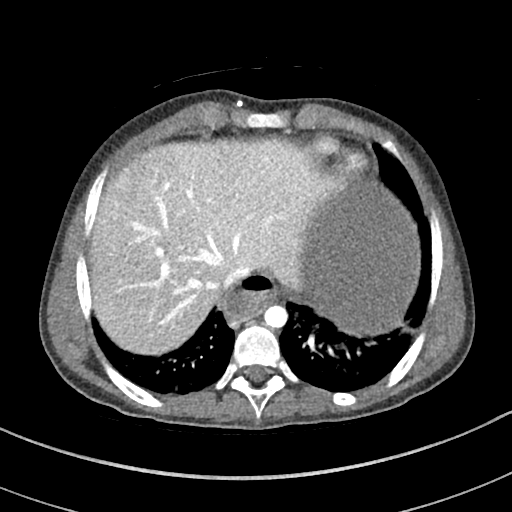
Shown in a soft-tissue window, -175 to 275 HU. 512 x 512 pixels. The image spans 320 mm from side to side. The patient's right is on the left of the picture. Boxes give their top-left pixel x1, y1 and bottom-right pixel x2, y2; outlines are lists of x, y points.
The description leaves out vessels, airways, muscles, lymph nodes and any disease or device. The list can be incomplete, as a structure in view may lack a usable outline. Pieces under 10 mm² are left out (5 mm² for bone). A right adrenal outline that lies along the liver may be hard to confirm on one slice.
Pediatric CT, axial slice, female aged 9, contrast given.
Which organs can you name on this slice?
Liver, right lung, gallbladder, esophagus, spinal canal, left lung, stomach and heart.
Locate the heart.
At x1=309 y1=134 x2=370 y2=178.
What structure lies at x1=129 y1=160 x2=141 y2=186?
Gallbladder.
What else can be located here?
Liver: outline [206, 141, 296, 142, 306, 149, 316, 169, 346, 183, 317, 206, 305, 226, 301, 289, 286, 286, 266, 267, 238, 266, 225, 277, 209, 311, 183, 342, 160, 354, 131, 351, 110, 338, 94, 306, 89, 252, 100, 206, 111, 181, 124, 167, 128, 167, 128, 184, 132, 188, 140, 185, 143, 157, 150, 150, 169, 144]
Right lung: outline [211, 314, 214, 318, 219, 314, 221, 322, 233, 331, 231, 354, 225, 369, 214, 381, 199, 388, 189, 381, 189, 389, 185, 393, 180, 391, 179, 383, 174, 383, 163, 393, 141, 385, 125, 375, 107, 357, 95, 331, 98, 328, 116, 348, 129, 353, 132, 359, 135, 356, 162, 358, 160, 364, 173, 365, 179, 362, 183, 368, 188, 362, 194, 370, 199, 359, 197, 357, 191, 359, 186, 355, 179, 359, 170, 354, 179, 350, 194, 336]
Esophagus: x1=223 y1=272 x2=276 y2=317
Spinal canal: x1=249 y1=365 x2=265 y2=382
Left lung: outline [291, 305, 295, 309, 307, 309, 316, 318, 332, 324, 336, 332, 357, 341, 351, 345, 347, 343, 348, 338, 345, 337, 338, 343, 329, 343, 325, 340, 317, 342, 316, 335, 320, 332, 321, 323, 316, 321, 309, 326, 307, 338, 300, 346, 303, 350, 307, 350, 311, 360, 315, 355, 321, 358, 328, 356, 335, 361, 335, 368, 337, 369, 341, 366, 340, 360, 343, 357, 351, 361, 352, 354, 354, 353, 358, 358, 361, 358, 364, 353, 364, 347, 379, 346, 383, 341, 389, 342, 394, 337, 400, 338, 402, 336, 407, 338, 406, 349, 399, 360, 384, 375, 372, 383, 365, 383, 362, 387, 348, 391, 333, 391, 325, 387, 319, 387, 301, 379, 292, 370, 282, 352, 280, 337, 289, 320, 294, 322, 291, 328, 292, 333, 297, 328, 302, 327, 297, 321, 300, 317, 300, 312, 292, 308]; outline [377, 146, 396, 160, 407, 173, 421, 205, 421, 215, 425, 219, 429, 229, 429, 249, 431, 254, 429, 293, 425, 302, 423, 316, 415, 325, 412, 324, 414, 317, 409, 316, 409, 310, 418, 291, 422, 275, 422, 239, 418, 229, 418, 221, 412, 211, 402, 198, 382, 179, 380, 162, 375, 151]
Stomach: outline [364, 180, 380, 184, 403, 205, 414, 224, 420, 251, 417, 281, 403, 313, 390, 326, 368, 334, 348, 331, 313, 308, 303, 296, 304, 246, 314, 214, 347, 185]
Bones: x1=76 y1=257 x2=91 y2=317; outline [104, 172, 105, 175, 102, 177, 103, 182, 101, 185, 101, 191, 95, 213, 95, 218, 89, 232, 86, 234, 86, 223, 84, 219, 88, 197, 96, 180]; outline [107, 365, 123, 378, 147, 392, 161, 405, 153, 407, 141, 404, 125, 394, 109, 376, 106, 368]; x1=216 y1=364 x2=236 y2=388; outline [276, 375, 281, 378, 284, 384, 281, 388, 275, 391, 267, 399, 258, 417, 248, 397, 243, 392, 232, 387, 231, 385, 237, 377, 241, 376, 248, 383, 248, 386, 250, 388, 259, 390, 265, 388, 268, 384, 267, 383]; x1=234 y1=325 x2=279 y2=366; x1=248 y1=114 x2=281 y2=126; x1=279 y1=362 x2=296 y2=381; x1=333 y1=393 x2=355 y2=405; x1=384 y1=141 x2=397 y2=154; outline [422, 334, 423, 341, 421, 347, 410, 368, 397, 382, 389, 386, 388, 384, 392, 371, 415, 341]; x1=431 y1=217 x2=442 y2=303
Skin surface: outline [208, 89, 225, 89, 266, 99, 333, 98, 352, 102, 393, 120, 422, 146, 437, 169, 449, 198, 468, 261, 475, 308, 475, 326, 469, 350, 443, 382, 399, 407, 358, 421, 232, 430, 169, 425, 129, 417, 85, 397, 58, 373, 40, 337, 40, 298, 56, 234, 78, 177, 98, 147, 125, 122, 170, 98]